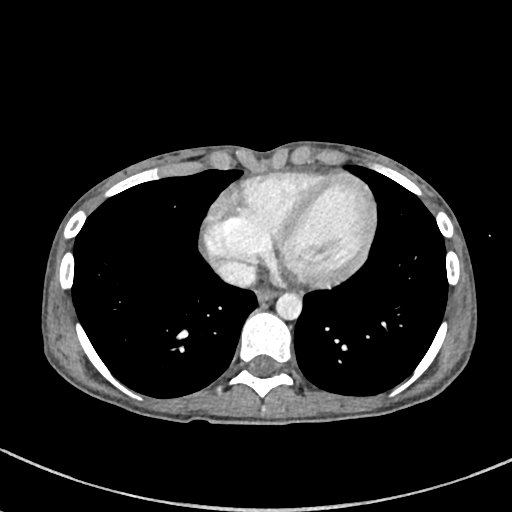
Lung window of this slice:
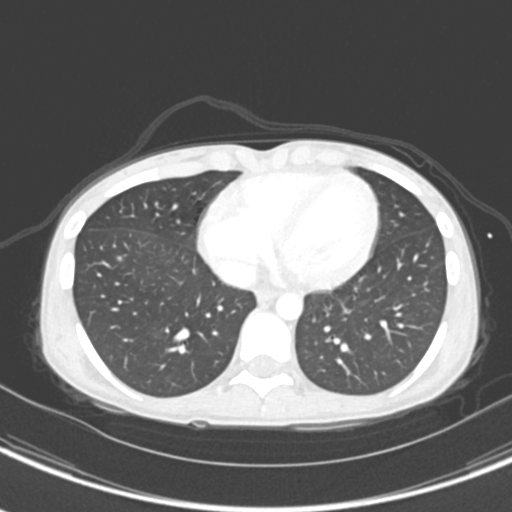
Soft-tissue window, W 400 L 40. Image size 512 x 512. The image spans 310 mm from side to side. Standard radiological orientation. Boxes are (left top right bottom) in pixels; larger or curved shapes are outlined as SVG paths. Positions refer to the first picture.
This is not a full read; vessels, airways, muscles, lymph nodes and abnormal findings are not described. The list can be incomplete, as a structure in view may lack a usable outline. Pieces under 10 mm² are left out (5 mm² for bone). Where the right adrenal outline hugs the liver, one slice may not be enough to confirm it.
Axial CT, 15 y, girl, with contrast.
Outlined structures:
| Label | Position |
|---|---|
| Spinal canal | (249 356 278 377) |
| Right lung | outline M207 170H238L240 175L209 204L197 228V251L223 283L251 291L256 305L241 324L229 364L210 383L184 395L155 397L123 383L102 360L82 326L72 297L74 243L86 219L109 198L145 182L193 176Z with a hole M183 327L189 331V336L175 340V335Z with a hole M182 343L186 349L182 354L169 351Z; 103.5 cm² |
| Left lung | outline M352 166L381 174L415 195L434 218L445 247L447 298L439 326L413 370L392 387L372 395H345L314 384L302 372L294 348V330L302 313L304 297L310 292L339 286L354 275L370 255L378 228V203L370 186L349 169Z; 75.0 cm² |
| Heart | outline M308 166L343 170L360 180L371 192L375 202V226L361 264L343 281L322 289L239 287L223 279L200 247L202 224L216 200L240 178L269 170Z; 65.8 cm² |
| Esophagus | (257 289 283 302) |
| Right breast | outline M156 158H165L166 160L157 165L132 173L108 187L101 188V186L105 182L127 168Z; 1.8 cm² |
| Bones | (59 253 73 288); outline M79 211H81L84 214V221L75 235L71 237H66L64 235L65 227L72 216Z; outline M78 324L83 330L91 346L110 375L121 386L134 395L138 396L140 399L132 397L122 391L107 379L92 363L78 339L76 331V325Z; outline M154 169L157 170V178H151L132 185L112 195H106V192L119 182L136 174Z; outline M243 370L247 371L257 378L262 379L270 378L284 373L291 378L292 382L290 384L281 383L271 388L263 396H261L247 384L239 382L230 383V381Z; (240 313 290 362); outline M376 166L387 168L401 174L412 182L419 189L420 193L417 194L411 191L392 178L378 171L375 169Z; outline M443 323L446 324L445 337L429 365L410 384L399 392L391 395L396 389L413 376L416 368L428 351L438 330Z; (437 212 453 236); (446 252 459 284) |
| Skin surface | outline M305 140L356 146L396 161L425 181L455 216L473 269L477 328L467 363L447 387L426 401L384 415L324 423L225 425L206 421H169L134 413L85 393L55 370L42 344L41 307L46 264L62 220L86 192L132 164L175 150L218 145L268 150Z |